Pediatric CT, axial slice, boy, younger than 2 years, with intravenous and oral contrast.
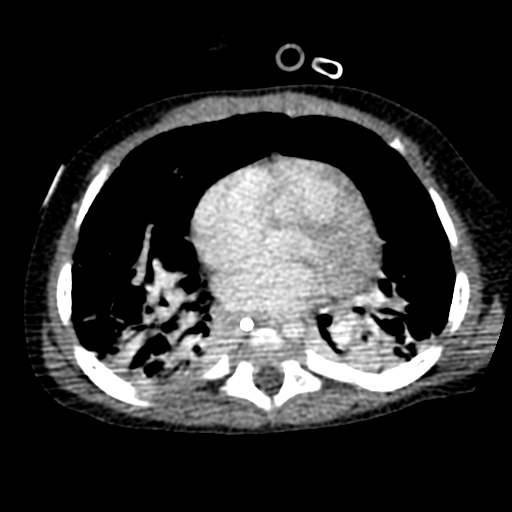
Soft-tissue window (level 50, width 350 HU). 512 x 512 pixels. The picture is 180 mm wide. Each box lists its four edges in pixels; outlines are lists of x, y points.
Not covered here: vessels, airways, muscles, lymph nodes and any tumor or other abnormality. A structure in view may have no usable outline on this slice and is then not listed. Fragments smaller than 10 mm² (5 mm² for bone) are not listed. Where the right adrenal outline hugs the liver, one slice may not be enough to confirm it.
On this slice:
Vertebral canal at left=256, top=363, right=281, bottom=387. Right lung: outline (263, 112) (281, 116) (280, 150) (273, 150) (216, 179) (203, 190) (193, 208) (183, 238) (194, 254) (197, 285) (190, 291) (186, 290) (181, 285) (184, 274) (178, 269) (167, 268) (157, 255) (150, 255) (146, 242) (130, 280) (130, 285) (142, 298) (135, 310) (136, 319) (125, 319) (110, 312) (111, 339) (94, 347) (86, 346) (73, 320) (74, 255) (84, 219) (112, 174) (133, 150) (159, 134); left=134, top=348, right=148, bottom=364. Left lung at outline (284, 116) (290, 119) (322, 116) (361, 126) (394, 150) (417, 178) (441, 224) (453, 268) (451, 301) (445, 322) (438, 331) (429, 330) (424, 337) (416, 337) (411, 332) (410, 321) (414, 318) (409, 310) (411, 302) (398, 291) (397, 284) (385, 270) (387, 242) (364, 195) (336, 165) (283, 153). Heart at outline (271, 157) (322, 162) (341, 172) (357, 189) (381, 245) (381, 265) (367, 288) (320, 308) (289, 315) (239, 307) (223, 299) (214, 289) (194, 244) (193, 220) (198, 203) (220, 179). Esophagus: left=234, top=312, right=259, bottom=333. The bone is at left=57, top=263, right=71, bottom=323; outline (76, 346) (92, 353) (99, 362) (111, 370) (118, 378) (124, 382) (129, 383) (134, 389) (134, 396) (138, 400) (146, 402) (147, 404) (138, 405) (118, 399) (108, 394) (98, 386) (85, 373) (77, 362) (75, 357); outline (105, 167) (107, 169) (105, 177) (77, 226) (77, 216) (86, 192) (94, 179); left=204, top=354, right=228, bottom=378; outline (241, 362) (248, 362) (253, 368) (251, 373) (253, 385) (269, 399) (270, 407) (268, 409) (257, 405) (247, 398) (230, 395) (223, 388) (227, 385) (228, 380) (234, 374) (238, 365); left=251, top=328, right=280, bottom=344; outline (289, 360) (296, 361) (304, 371) (306, 371) (316, 378) (319, 381) (319, 387) (312, 391) (296, 393) (281, 404) (276, 405) (274, 397) (279, 393) (284, 383) (285, 377) (282, 363); outline (431, 347) (440, 348) (437, 359) (413, 381) (387, 391) (370, 390) (353, 381) (340, 380) (324, 375) (311, 369) (306, 363) (306, 350) (314, 349) (317, 354) (328, 360) (351, 366) (366, 373) (380, 374) (401, 363) (409, 362) (420, 352); left=391, top=140, right=401, bottom=148; outline (431, 189) (440, 198) (451, 220) (456, 236) (455, 245) (452, 244) (444, 228) (440, 216) (438, 214) (436, 205) (430, 193); left=449, top=272, right=469, bottom=330. The body surface (skin) is at outline (284, 84) (331, 84) (359, 88) (416, 112) (443, 133) (503, 203) (511, 241) (509, 287) (495, 344) (475, 386) (461, 395) (418, 403) (366, 421) (257, 435) (119, 427) (56, 402) (43, 389) (30, 365) (24, 336) (23, 289) (40, 208) (63, 163) (110, 123) (150, 102) (187, 92).